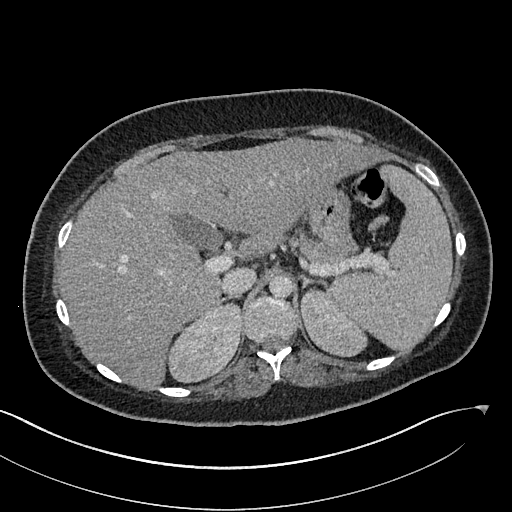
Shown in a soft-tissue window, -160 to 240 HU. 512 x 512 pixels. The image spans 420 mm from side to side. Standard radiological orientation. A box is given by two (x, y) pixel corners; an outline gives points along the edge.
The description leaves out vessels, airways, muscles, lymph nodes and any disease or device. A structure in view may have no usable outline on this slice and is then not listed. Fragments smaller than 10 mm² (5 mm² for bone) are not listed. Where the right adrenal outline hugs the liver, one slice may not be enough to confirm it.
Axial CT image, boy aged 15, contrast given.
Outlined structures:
[{"structure": "liver", "location": ["outline (289, 138) (368, 146) (389, 154) (390, 158) (337, 181) (291, 225) (284, 241) (262, 257) (247, 257) (240, 251) (238, 246) (245, 235) (239, 231) (190, 211) (171, 213) (168, 220) (173, 234) (197, 252) (207, 271) (219, 275) (219, 303) (175, 332) (167, 350) (165, 376) (158, 385) (129, 381) (89, 356) (78, 341) (57, 279) (61, 255) (85, 202) (110, 182) (173, 151) (233, 151)"], "area": "about 250.5 cm² on this slice"},
{"structure": "right kidney", "location": ["outline (228, 303) (236, 303) (240, 310) (240, 337) (230, 360) (217, 373) (204, 379) (181, 382) (173, 378) (169, 370) (168, 357) (175, 339) (193, 322)"], "area": "about 27.0 cm² on this slice"},
{"structure": "gallbladder", "location": ["(169, 212)-(223, 249)"], "area": "about 9.5 cm² on this slice"},
{"structure": "spinal canal", "location": ["(262, 334)-(285, 351)"]},
{"structure": "pancreas", "location": ["outline (298, 232) (303, 232) (329, 248) (349, 255) (347, 258) (337, 262) (325, 261) (321, 264) (314, 263) (306, 258) (298, 248) (292, 246) (289, 243) (291, 237)"], "area": "about 6.7 cm² on this slice"},
{"structure": "left kidney", "location": ["outline (310, 288) (317, 288) (322, 291) (362, 329) (367, 337) (367, 343) (360, 353) (353, 356) (335, 355) (321, 349) (311, 340) (302, 321) (300, 307) (302, 296)"], "area": "about 19.5 cm² on this slice"},
{"structure": "left adrenal gland", "location": ["outline (303, 273) (312, 279) (321, 279) (327, 282) (328, 284) (327, 286) (323, 286) (319, 283) (312, 282) (309, 283) (302, 292) (301, 291) (303, 284)"], "area": "about 1.3 cm² on this slice"},
{"structure": "stomach", "location": ["(308, 187)-(359, 252)"], "area": "about 15.0 cm² on this slice"},
{"structure": "spleen", "location": ["outline (383, 164) (405, 170) (431, 191) (445, 213) (451, 236) (452, 267) (446, 298) (429, 331) (403, 352) (391, 349) (373, 336) (328, 294) (332, 282) (349, 272) (387, 274) (391, 269) (388, 252) (402, 225) (405, 205) (391, 191) (380, 169)"], "area": "about 79.8 cm² on this slice"},
{"structure": "large intestine", "location": ["(348, 166)-(389, 207)", "outline (382, 213) (388, 216) (387, 222) (376, 230) (370, 232) (367, 228) (368, 224) (373, 218)"], "area": "about 10.1 cm² on this slice"},
{"structure": "skeleton", "location": ["(56, 300)-(68, 324)", "outline (67, 223) (69, 223) (71, 227) (65, 242) (60, 246) (58, 242) (58, 236) (63, 226)", "outline (98, 364) (101, 364) (111, 370) (120, 379) (120, 381) (116, 381) (102, 374) (97, 368)", "(160, 388)-(189, 396)", "outline (287, 347) (289, 347) (291, 350) (281, 360) (279, 364) (278, 378) (276, 379) (273, 368) (265, 359) (258, 355) (258, 352) (266, 352) (274, 356) (282, 349)", "outline (389, 357) (392, 357) (393, 359) (387, 365) (375, 369) (368, 369) (367, 367) (372, 361)", "outline (420, 164) (429, 167) (428, 168) (437, 178) (437, 185) (430, 183) (419, 172) (418, 166)", "outline (445, 304) (449, 304) (449, 311) (447, 315) (439, 323) (435, 325) (436, 319) (442, 307)", "(456, 233)-(465, 254)"]},
{"structure": "outer skin contour", "location": ["outline (287, 88) (336, 90) (386, 106) (424, 132) (457, 165) (485, 219) (493, 259) (489, 307) (471, 349) (450, 367) (388, 395) (348, 409) (282, 425) (197, 427) (144, 421) (97, 407) (56, 384) (38, 363) (28, 338) (22, 307) (22, 280) (34, 219) (66, 163) (99, 131) (145, 108) (188, 98)"]}]